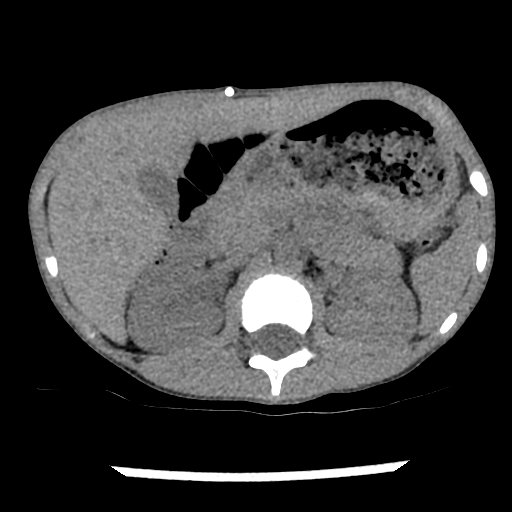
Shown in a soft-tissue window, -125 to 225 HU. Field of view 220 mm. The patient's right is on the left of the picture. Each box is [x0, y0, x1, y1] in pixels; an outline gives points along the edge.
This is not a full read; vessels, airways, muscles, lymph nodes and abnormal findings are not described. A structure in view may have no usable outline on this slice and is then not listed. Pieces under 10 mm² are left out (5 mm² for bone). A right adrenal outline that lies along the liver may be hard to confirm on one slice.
Transverse CT slice, boy aged 6.
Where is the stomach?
Outline 366,97 388,98 420,110 440,127 451,145 458,167 458,192 444,214 426,230 410,239 391,239 380,232 373,216 364,210 311,207 296,189 272,183 246,184 218,204 216,196 219,190 250,152 292,126; 37.4 cm².
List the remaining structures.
Liver: outline 332,95 351,98 296,123 203,135 190,145 183,165 176,171 158,165 140,167 134,174 135,187 166,218 168,228 157,253 135,271 125,290 124,342 116,341 72,303 63,284 52,238 49,200 53,183 64,162 95,127 108,118 146,108; 43.7 cm²
Large intestine: outline 279,128 279,131 250,149 236,163 193,218 191,235 205,255 181,255 149,267 137,279 126,305 126,294 134,276 161,251 166,242 170,221 180,206 175,175 186,164 194,143 205,137; outline 450,214 453,214 454,216 453,224 445,226 444,235 430,248 419,253 415,247 416,239 424,235 439,221; 11.4 cm²
Right kidney: outline 183,257 201,257 205,260 206,269 225,275 222,324 213,335 197,343 169,352 150,351 139,346 130,335 128,308 139,280 148,271; 13.7 cm²
Gallbladder: [136, 167, 178, 215]; 2.6 cm²
Duodenum: [194, 200, 215, 246]; 1.2 cm²
Pancreas: outline 250,185 289,188 297,192 302,201 283,229 266,243 249,251 210,258 207,250 214,240 212,216 233,194; [324, 224, 401, 273]; 13.2 cm²
Spinal canal: [253, 323, 297, 360]
Small intestine: outline 302,205 313,210 352,210 367,214 375,226 376,235 369,236 357,225 346,223 332,231 325,238 322,255 308,253 291,244 275,244 275,240 286,229; 4.7 cm²
Left kidney: outline 367,270 394,276 411,294 417,321 409,340 391,343 358,339 334,333 328,328 326,312 333,302 339,283 352,271; 9.9 cm²
Spleen: outline 467,192 473,195 477,214 476,242 469,278 459,301 450,313 432,331 420,335 421,309 411,281 411,266 414,260 429,254 451,235 458,218 459,202; 9.1 cm²
Bones: [46, 257, 57, 275]; outline 269,274 278,274 297,281 309,295 311,320 303,333 286,323 279,322 266,323 253,331 247,330 244,326 242,322 244,295 255,280; outline 303,349 306,349 311,354 311,356 303,366 292,368 284,375 282,378 279,393 277,395 274,395 271,391 271,382 267,373 262,369 252,367 249,364 249,360 255,355 263,355 272,360 277,361; [440, 313, 456, 333]; [470, 172, 487, 195]; [476, 244, 486, 271]
Skin surface: outline 328,82 403,82 422,88 451,110 481,157 495,200 495,249 483,292 463,324 434,353 396,379 361,391 278,407 194,401 169,395 135,379 95,351 66,322 52,302 32,245 28,198 38,167 54,141 69,126 95,110 149,94 190,88 237,86 262,89